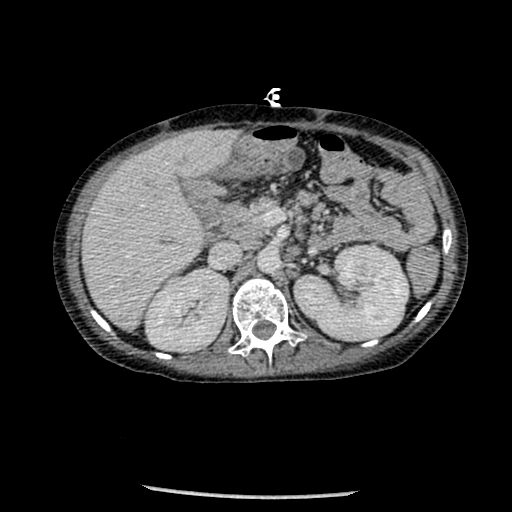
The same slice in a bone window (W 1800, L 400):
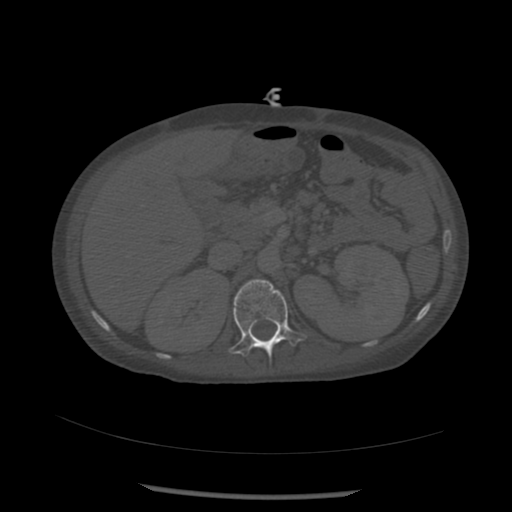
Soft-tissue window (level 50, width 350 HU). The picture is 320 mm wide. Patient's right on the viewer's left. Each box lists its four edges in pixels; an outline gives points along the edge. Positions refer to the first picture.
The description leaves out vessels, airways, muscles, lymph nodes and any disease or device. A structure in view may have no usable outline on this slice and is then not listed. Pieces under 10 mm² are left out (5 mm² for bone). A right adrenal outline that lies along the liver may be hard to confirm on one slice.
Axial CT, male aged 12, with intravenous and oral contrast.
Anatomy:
[{"structure": "spinal canal", "location": ["left=252, top=320, right=276, bottom=340"]},
{"structure": "liver", "location": ["outline (205, 130) (239, 132) (224, 164) (201, 175) (180, 175) (176, 179) (184, 199) (199, 219) (203, 245) (187, 266) (166, 276) (156, 286) (139, 324) (126, 331) (99, 309) (86, 284) (81, 246) (88, 214) (105, 182) (127, 160) (175, 136)"]},
{"structure": "pancreas", "location": ["outline (262, 197) (276, 197) (279, 199) (279, 204) (277, 207) (250, 219) (242, 225) (237, 226) (232, 224) (239, 209) (242, 206)"]},
{"structure": "duodenum", "location": ["outline (236, 200) (238, 200) (240, 203) (231, 219) (230, 228) (222, 237) (215, 240) (210, 239) (205, 230) (206, 221) (216, 213) (221, 204) (224, 202) (233, 202)"]},
{"structure": "small intestine", "location": ["outline (296, 146) (301, 146) (305, 150) (305, 161) (299, 168) (283, 175) (266, 176) (228, 195) (209, 216) (202, 217) (182, 190) (180, 184) (182, 180) (199, 178) (220, 170) (234, 156) (272, 161)", "outline (370, 162) (387, 171) (403, 175) (416, 171) (421, 175) (438, 221) (435, 234) (404, 250) (382, 241) (360, 239) (320, 251) (308, 243) (308, 238) (313, 234) (324, 234) (336, 218) (346, 213) (343, 206) (330, 198) (327, 187) (351, 184) (367, 172)"]},
{"structure": "large intestine", "location": ["left=233, top=123, right=299, bottom=158", "left=317, top=132, right=366, bottom=183", "left=406, top=244, right=440, bottom=297"]},
{"structure": "right kidney", "location": ["outline (197, 268) (208, 268) (228, 281) (228, 310) (223, 325) (211, 343) (196, 351) (168, 352) (154, 347) (145, 330) (145, 315) (154, 294) (166, 279) (185, 276)"]},
{"structure": "left kidney", "location": ["outline (360, 244) (382, 248) (398, 261) (409, 282) (409, 294) (402, 320) (389, 333) (374, 339) (349, 341) (326, 334) (315, 320) (304, 314) (294, 299) (293, 285) (303, 275) (318, 276) (331, 285) (343, 303) (349, 304) (356, 294) (339, 282) (334, 263) (342, 250)"]},
{"structure": "skeleton", "location": ["outline (92, 311) (94, 311) (108, 325) (108, 331) (97, 322) (91, 313)", "left=156, top=353, right=170, bottom=358", "outline (253, 279) (266, 280) (281, 293) (287, 306) (287, 325) (292, 331) (300, 333) (304, 337) (295, 345) (289, 344) (287, 339) (282, 339) (273, 345) (270, 358) (267, 352) (260, 347) (252, 347) (246, 355) (229, 351) (242, 336) (233, 316) (234, 297) (245, 283) with a hole (263, 318) (276, 325) (274, 333) (267, 340) (257, 338) (251, 331) (253, 325)", "left=363, top=340, right=377, bottom=346", "left=416, top=303, right=430, bottom=321", "left=444, top=230, right=451, bottom=251"]},
{"structure": "outer skin contour", "location": ["outline (257, 102) (268, 106) (288, 104) (340, 110) (375, 118) (419, 142) (449, 178) (467, 229) (467, 268) (463, 286) (442, 326) (399, 365) (374, 373) (322, 381) (179, 381) (133, 371) (109, 361) (86, 342) (69, 317) (56, 286) (52, 246) (62, 206) (81, 174) (108, 147) (141, 128) (207, 106)"]}]